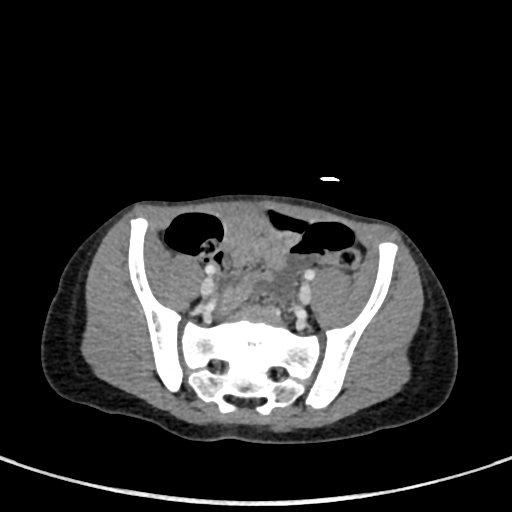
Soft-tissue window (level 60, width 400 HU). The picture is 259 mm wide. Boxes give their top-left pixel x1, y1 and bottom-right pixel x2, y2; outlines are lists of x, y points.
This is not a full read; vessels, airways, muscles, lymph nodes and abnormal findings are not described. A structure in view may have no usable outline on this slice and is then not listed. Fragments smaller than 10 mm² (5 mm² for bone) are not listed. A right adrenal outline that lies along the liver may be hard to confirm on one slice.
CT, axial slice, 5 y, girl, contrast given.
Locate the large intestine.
Outline [185, 211, 208, 212, 216, 215, 222, 221, 225, 235, 220, 247, 213, 254, 203, 258, 195, 258, 180, 253, 163, 242, 162, 232, 165, 226, 175, 215]; outline [350, 247, 357, 248, 362, 254, 361, 260, 355, 269, 344, 269, 335, 265, 318, 262, 318, 260, 326, 254, 339, 252].
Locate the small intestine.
Outline [259, 207, 276, 208, 307, 219, 341, 220, 361, 237, 368, 253, 364, 256, 355, 245, 324, 253, 301, 272, 291, 303, 250, 300, 217, 320, 215, 313, 221, 300, 217, 267, 214, 263, 202, 265, 200, 261, 213, 256, 224, 243, 227, 229, 223, 216].
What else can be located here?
Skeleton: outline [137, 218, 142, 218, 147, 223, 143, 238, 143, 265, 151, 293, 160, 304, 174, 311, 179, 317, 176, 344, 181, 368, 181, 382, 173, 391, 166, 386, 156, 368, 146, 316, 130, 278, 128, 254, 131, 222]; outline [242, 320, 283, 328, 297, 336, 313, 336, 317, 340, 319, 352, 310, 374, 296, 380, 302, 391, 289, 404, 274, 407, 268, 413, 261, 413, 258, 409, 267, 401, 264, 396, 230, 393, 222, 398, 233, 409, 223, 412, 215, 402, 204, 400, 189, 381, 195, 370, 186, 363, 182, 349, 186, 325, 192, 323, 211, 328] with a hole [213, 357, 229, 364, 224, 375, 213, 376, 204, 369] with a hole [273, 365, 286, 368, 290, 377, 280, 383, 271, 381, 266, 372]; outline [386, 242, 394, 244, 396, 252, 385, 297, 355, 345, 338, 392, 325, 406, 314, 407, 307, 402, 307, 398, 324, 359, 327, 332, 349, 325, 365, 307, 376, 281, 380, 246]
Outer skin contour: outline [235, 193, 312, 200, 347, 213, 388, 222, 414, 242, 445, 292, 457, 339, 455, 381, 446, 400, 436, 410, 407, 425, 354, 439, 287, 446, 183, 439, 148, 423, 81, 405, 54, 390, 42, 367, 42, 331, 62, 272, 79, 245, 117, 212, 137, 202, 187, 202]